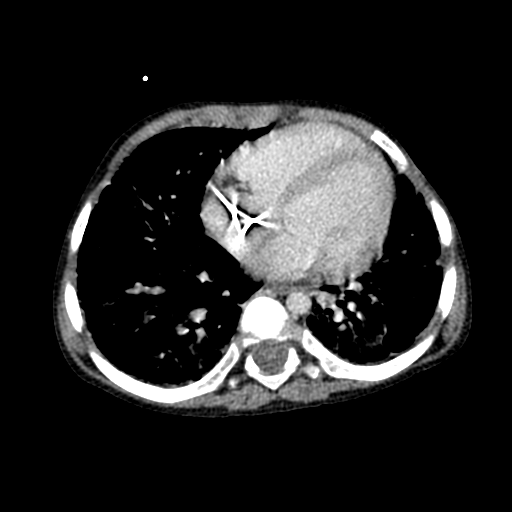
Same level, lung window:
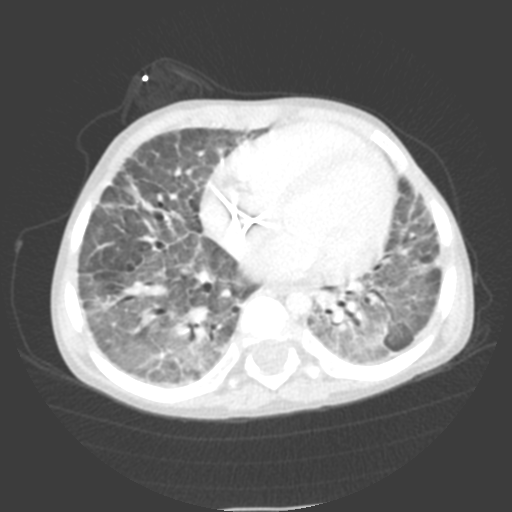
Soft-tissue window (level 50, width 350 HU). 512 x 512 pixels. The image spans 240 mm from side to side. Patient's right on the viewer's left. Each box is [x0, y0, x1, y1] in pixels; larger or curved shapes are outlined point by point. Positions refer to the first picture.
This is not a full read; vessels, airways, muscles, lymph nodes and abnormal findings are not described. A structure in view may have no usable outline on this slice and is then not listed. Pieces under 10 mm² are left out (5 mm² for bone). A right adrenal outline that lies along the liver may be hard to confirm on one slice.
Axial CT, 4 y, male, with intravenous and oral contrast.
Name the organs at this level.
Right lung, heart, spinal canal, esophagus and left lung.
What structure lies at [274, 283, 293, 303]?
Esophagus.
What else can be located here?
Right lung: outline 185,128 241,133 229,152 224,147 216,149 219,158 202,186 197,212 202,231 197,235 212,240 237,263 239,274 232,280 235,285 242,286 246,281 256,287 244,299 236,297 233,300 233,305 238,308 237,319 233,332 220,344 223,350 220,361 213,363 197,379 155,383 135,374 132,364 112,360 100,348 88,319 96,312 107,311 125,296 134,296 145,298 147,305 138,313 138,324 129,332 136,334 145,326 156,331 158,316 154,309 160,306 158,298 168,293 167,287 158,282 148,285 137,279 112,299 109,295 104,299 96,296 92,300 93,307 86,309 78,287 78,258 90,217 100,203 102,193 112,185 126,160 152,138 with a hole 130,183 155,207 167,211 173,209 181,215 182,221 172,220 173,232 160,212 149,212 139,204 136,209 127,207 135,202 128,191 with a hole 145,218 156,230 158,239 154,244 159,252 140,239 149,232 143,222 with a hole 191,259 196,270 205,265 216,280 197,287 197,281 190,274 180,271 with a hole 222,279 228,280 226,284 232,292 230,298 219,296 with a hole 197,305 205,305 210,311 202,324 205,335 199,339 194,327 187,327 178,334 168,323 167,311 172,309 181,314
Heart: outline 306,121 334,123 363,139 380,154 393,180 389,218 374,261 358,276 339,284 279,281 255,275 218,241 201,214 202,202 212,178 236,150 275,130
Spinal canal: outline 270,340 283,344 286,349 286,358 284,362 277,370 271,372 262,370 255,362 253,356 253,351 257,345 262,342
Left lung: outline 401,177 407,180 414,195 421,197 424,212 434,227 439,251 432,264 441,271 439,290 427,322 408,345 397,351 389,350 384,359 360,363 338,355 323,341 333,330 348,330 354,336 353,323 366,320 375,336 369,347 373,350 385,344 391,321 389,309 395,306 389,293 393,290 377,285 373,276 377,265 392,261 393,252 386,250 386,244 400,195 397,182; [331, 294, 348, 312]; [354, 289, 371, 308]
Bones: outline 68,284 73,288 75,292 80,309 82,323 79,331 73,326 65,305 65,290; [71, 203, 90, 250]; outline 232,344 237,348 237,359 215,388 175,402 148,399 124,389 101,371 91,355 92,352 95,353 118,371 135,380 159,388 173,389 187,386 200,380 220,362; outline 260,296 271,298 278,302 285,311 287,317 284,320 284,323 278,334 282,337 285,336 286,337 284,339 278,339 276,337 267,337 261,339 252,332 245,331 242,328 242,317 247,305 255,298; outline 291,348 295,351 295,354 299,361 295,366 294,370 275,388 272,388 264,384 251,375 245,367 248,356 251,356 254,363 259,369 258,372 261,375 274,376 280,374 285,370 284,365 287,361 288,353; outline 305,330 330,353 345,362 358,366 373,366 388,362 416,347 430,336 432,338 426,349 416,359 394,374 378,380 359,380 347,377 336,377 329,374 322,367 321,361 304,347 302,338; outline 376,130 389,139 401,152 405,159 405,164 403,168 402,165 396,159 393,158 371,138 371,136; outline 432,201 434,201 441,208 449,222 451,230 451,239 448,244 443,243 441,240 432,211; outline 452,267 455,270 456,275 455,290 451,307 448,313 445,316 443,316 442,310 439,306 441,289 445,275
Skin surface: outline 281,99 328,101 372,117 395,137 437,194 455,224 470,275 471,323 461,346 437,365 363,397 263,415 191,417 161,413 128,403 82,379 65,359 56,336 52,311 54,279 76,208 108,150 134,124 176,104